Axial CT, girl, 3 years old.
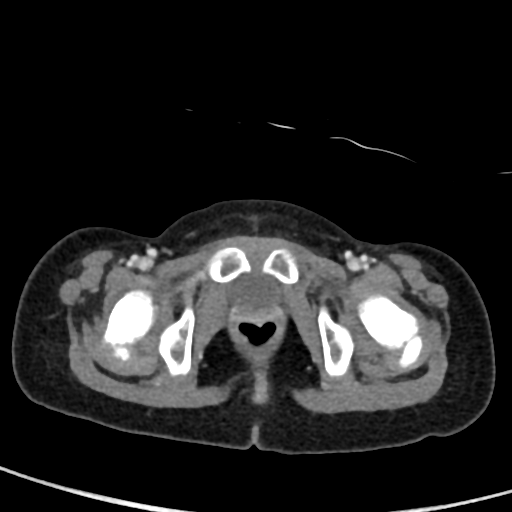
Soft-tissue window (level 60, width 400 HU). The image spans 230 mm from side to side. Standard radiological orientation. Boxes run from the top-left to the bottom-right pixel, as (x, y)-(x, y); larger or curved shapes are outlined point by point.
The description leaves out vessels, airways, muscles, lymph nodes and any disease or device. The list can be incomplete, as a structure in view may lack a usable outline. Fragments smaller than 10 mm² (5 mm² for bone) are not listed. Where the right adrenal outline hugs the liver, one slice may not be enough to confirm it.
Structures:
Right proximal femur at outline (131, 289) (143, 289) (150, 292) (157, 311) (153, 323) (145, 335) (129, 348) (129, 358) (122, 360) (116, 357) (111, 349) (102, 343) (101, 340) (114, 305) (126, 291). Urinary bladder at outline (247, 273) (262, 273) (272, 276) (278, 282) (281, 288) (281, 296) (278, 303) (264, 308) (245, 308) (235, 305) (230, 297) (231, 286) (240, 276). Rectum: outline (272, 317) (278, 318) (281, 323) (280, 332) (275, 343) (265, 353) (259, 356) (255, 356) (247, 352) (240, 345) (236, 338) (234, 332) (235, 320) (237, 318) (262, 319). Left proximal femur at outline (375, 293) (387, 297) (402, 310) (413, 314) (417, 320) (418, 331) (422, 340) (421, 349) (417, 359) (407, 367) (404, 368) (398, 363) (407, 343) (405, 341) (401, 346) (393, 350) (385, 349) (373, 339) (360, 319) (357, 311) (358, 306). Other bones at outline (186, 310) (190, 310) (193, 314) (193, 330) (191, 335) (189, 368) (184, 373) (173, 374) (160, 352) (160, 340) (165, 330) (175, 323); outline (227, 248) (236, 248) (240, 250) (244, 254) (249, 267) (247, 270) (240, 272) (227, 281) (217, 281) (210, 274) (210, 265) (216, 254); outline (276, 250) (284, 251) (292, 260) (297, 271) (297, 278) (295, 281) (291, 283) (286, 283) (264, 269) (264, 264) (266, 260); outline (322, 312) (325, 312) (334, 323) (345, 329) (351, 339) (351, 356) (346, 369) (339, 375) (330, 374) (325, 366) (324, 351) (318, 324) (318, 318). Skin surface: outline (237, 199) (292, 203) (327, 218) (364, 240) (423, 244) (456, 261) (477, 288) (491, 327) (495, 378) (491, 397) (482, 413) (458, 432) (399, 447) (355, 453) (292, 455) (223, 449) (125, 433) (50, 410) (25, 394) (12, 366) (14, 319) (30, 272) (53, 244) (71, 232) (89, 227) (152, 234) (190, 212).